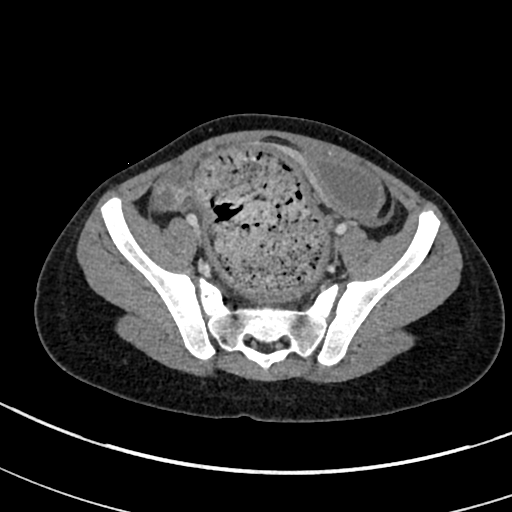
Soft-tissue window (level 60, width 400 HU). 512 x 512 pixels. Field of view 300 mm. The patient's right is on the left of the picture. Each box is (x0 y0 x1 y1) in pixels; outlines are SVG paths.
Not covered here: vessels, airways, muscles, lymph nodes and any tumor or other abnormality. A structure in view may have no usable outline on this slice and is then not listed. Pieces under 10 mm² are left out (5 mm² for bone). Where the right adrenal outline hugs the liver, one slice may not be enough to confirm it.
CT, axial slice, 10-year-old female, contrast given.
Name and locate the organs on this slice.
The large intestine is at outline M230 144H264L278 148L299 165L311 189L242 186L209 194L197 205L183 211L162 212L150 206V191L159 175L181 162L197 163L212 150Z; about 21.8 cm² on this slice. The rectum is at outline M246 188L305 189L319 206L328 234V257L319 282L305 297L277 304L252 302L229 290L212 267L203 243L200 203L220 192Z; about 43.2 cm² on this slice. Urinary bladder at outline M306 152L353 162L371 171L379 179L382 186V200L377 212L371 217L364 218L350 215L343 210L325 190L308 163L305 156Z; about 10.6 cm² on this slice. Skeleton: outline M112 198L120 200L125 223L141 250L162 269L185 274L190 279L208 341L214 350L208 358L197 357L186 347L175 320L157 290L114 243L101 211L102 206Z; outline M201 278L219 290L222 304L231 314L264 309L305 312L324 290L337 285V292L325 318L323 335L311 352L302 355L292 350L283 359L264 368L241 350H228L216 340L208 326L211 316L206 313L201 300Z with a hole M245 333L267 341L287 334L292 345L288 350L262 354L242 343Z; outline M430 210L440 223L420 264L375 303L355 331L343 356L331 365L321 363L318 356L347 285L353 281L378 278L388 271L409 247L418 228L420 214Z. The outer skin contour is at outline M240 113L293 116L339 128L381 151L447 202L489 264L499 286L505 312L499 351L491 366L476 382L446 399L374 419L328 425H274L249 419H197L140 407L79 381L50 357L36 330V286L49 251L80 206L107 179L188 130L215 118Z.